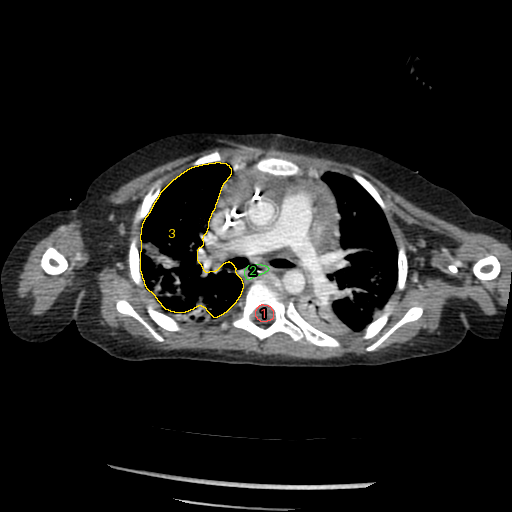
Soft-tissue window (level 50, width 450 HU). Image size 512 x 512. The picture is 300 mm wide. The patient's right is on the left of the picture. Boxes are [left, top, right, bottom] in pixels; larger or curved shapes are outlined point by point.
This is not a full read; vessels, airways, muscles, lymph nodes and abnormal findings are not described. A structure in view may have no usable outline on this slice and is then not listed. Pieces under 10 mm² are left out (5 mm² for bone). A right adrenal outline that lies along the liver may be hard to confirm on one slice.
CT, axial slice, 6 y, female, IV and oral contrast given.
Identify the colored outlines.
1: spinal canal
2: esophagus
3: right lung
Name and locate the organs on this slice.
- Right lung: outline 215,162 229,165 231,174 221,188 202,239 203,245 197,251 197,259 206,272 231,262 243,288 236,302 217,317 200,305 185,312 170,311 146,288 142,278 142,223 160,192 173,179 191,167
- Esophagus: [244, 264, 269, 279]
- Spinal canal: [255, 304, 273, 321]
- Left lung: outline 327,172 352,178 373,198 387,219 397,247 395,288 384,307 357,330 346,325 333,310 333,303 342,295 336,273 346,261 340,244 340,215 334,196 323,179
- Skeleton: outline 50,247 61,254 67,262 67,267 58,274 50,274 45,271 41,266 41,259; outline 120,300 126,301 142,320 162,338 162,340 158,340 139,320 133,316 119,312 116,307 116,304; outline 132,243 134,243 139,258 138,283 134,281 130,272 129,253; [138, 190, 159, 217]; outline 150,307 153,310 171,318 177,329 170,331 159,325 151,317 148,311; [196, 153, 219, 164]; outline 258,281 261,281 264,286 276,294 277,301 284,306 283,316 289,322 296,327 299,326 288,316 287,310 290,302 306,322 333,338 338,344 336,346 320,346 312,343 304,334 295,340 283,331 276,331 266,337 260,338 243,328 236,327 234,322 243,317 246,297 251,287 with a hole 262,303 271,306 275,311 276,317 274,323 265,330 259,328 249,320 249,315; outline 265,159 276,159 290,162 294,166 295,172 292,175 285,176 273,175 270,173 263,172 259,169 258,165 261,161; outline 355,176 361,177 373,187 379,195 383,203 383,206 358,181; [365, 314, 387, 338]; outline 413,307 420,307 422,309 422,313 417,319 406,322 396,328 378,346 372,350 367,349 389,331; [398, 250, 407, 288]; outline 490,255 494,256 497,259 500,265 500,270 494,278 489,280 482,280 476,276 473,271 473,267 479,260
- Outer skin contour: outline 190,132 225,135 268,132 372,150 448,190 477,214 509,228 510,302 499,328 488,337 467,337 440,353 379,365 351,364 343,367 274,367 191,358 132,361 108,353 71,328 43,341 22,338 12,328 1,300 0,270 1,263 20,237 39,220 77,204 92,183 125,156 157,140